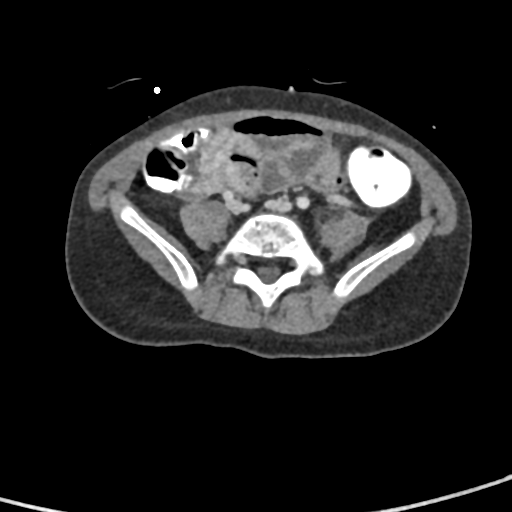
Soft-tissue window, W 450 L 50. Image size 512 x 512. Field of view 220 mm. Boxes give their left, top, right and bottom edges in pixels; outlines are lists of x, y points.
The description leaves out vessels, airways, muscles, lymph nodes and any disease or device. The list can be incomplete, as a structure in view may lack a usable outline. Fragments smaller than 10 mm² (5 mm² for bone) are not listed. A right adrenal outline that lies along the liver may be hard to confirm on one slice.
CT, axial slice, girl aged 4, contrast given.
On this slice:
| Label | Position |
|---|---|
| Small bowel | outline (257, 114) (299, 118) (332, 131) (332, 144) (340, 151) (341, 168) (348, 182) (339, 191) (332, 190) (326, 194) (308, 184) (297, 184) (266, 194) (259, 201) (251, 201) (246, 195) (259, 184) (258, 162) (252, 154) (239, 150) (228, 156) (222, 172) (227, 188) (211, 192) (206, 198) (186, 201) (157, 191) (146, 182) (142, 171) (143, 159) (148, 150) (159, 142) (190, 128) with a hole (191, 151) (201, 153) (197, 162) (200, 175) (197, 177) (184, 172) (188, 168) (186, 156) |
| Large bowel | left=223, top=152, right=258, bottom=193; left=326, top=193, right=358, bottom=208; outline (359, 144) (372, 144) (385, 148) (409, 167) (412, 183) (404, 197) (382, 207) (372, 207) (361, 200) (346, 171) (347, 158) |
| Bone | outline (126, 206) (129, 206) (133, 209) (148, 226) (182, 254) (191, 266) (196, 278) (197, 284) (193, 288) (188, 289) (182, 285) (174, 267) (165, 254) (153, 241) (122, 219) (121, 212); outline (270, 214) (287, 218) (296, 225) (321, 264) (321, 271) (313, 272) (315, 268) (309, 266) (300, 276) (299, 283) (286, 287) (269, 306) (265, 306) (258, 294) (248, 285) (234, 281) (237, 270) (247, 269) (262, 283) (268, 285) (276, 282) (284, 274) (294, 271) (298, 266) (295, 259) (283, 255) (265, 256) (231, 251) (225, 253) (221, 261) (219, 258) (248, 220); outline (408, 233) (412, 234) (414, 237) (414, 241) (409, 247) (395, 253) (378, 264) (367, 273) (346, 295) (338, 296) (335, 294) (334, 290) (336, 285) (348, 271) (364, 260) (390, 246) |
| Body surface (skin) | outline (244, 85) (315, 90) (354, 102) (408, 132) (451, 171) (469, 206) (471, 249) (457, 304) (432, 333) (404, 347) (359, 357) (262, 357) (210, 345) (140, 345) (111, 335) (86, 314) (70, 285) (64, 253) (70, 204) (83, 170) (103, 148) (155, 114) (203, 92) |